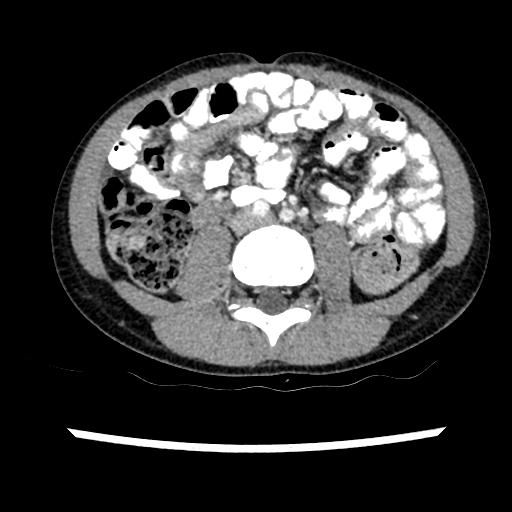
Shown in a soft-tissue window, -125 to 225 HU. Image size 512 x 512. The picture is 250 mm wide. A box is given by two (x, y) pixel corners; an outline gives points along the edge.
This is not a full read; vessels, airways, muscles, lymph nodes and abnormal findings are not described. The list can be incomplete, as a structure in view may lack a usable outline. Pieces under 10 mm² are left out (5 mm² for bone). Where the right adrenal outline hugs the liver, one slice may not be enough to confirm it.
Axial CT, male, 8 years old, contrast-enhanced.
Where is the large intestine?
Outline (111, 175) (117, 175) (129, 190) (138, 195) (150, 194) (160, 202) (184, 197) (189, 203) (195, 222) (193, 241) (179, 278) (163, 293) (138, 286) (126, 268) (114, 261) (108, 252) (104, 219) (97, 200) (101, 181); outline (379, 232) (389, 232) (400, 243) (417, 247) (421, 254) (421, 263) (409, 278) (392, 290) (382, 295) (371, 296) (363, 293) (354, 281) (350, 266) (350, 253) (357, 246) (367, 246).
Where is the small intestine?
Outline (252, 71) (290, 74) (326, 85) (353, 88) (396, 107) (411, 127) (427, 139) (441, 174) (445, 222) (433, 247) (423, 253) (417, 245) (400, 241) (387, 229) (376, 232) (367, 243) (361, 244) (341, 224) (319, 225) (312, 219) (305, 198) (318, 180) (327, 179) (351, 193) (357, 193) (367, 181) (374, 151) (393, 144) (375, 137) (364, 150) (351, 154) (341, 166) (330, 166) (323, 158) (322, 144) (344, 121) (343, 115) (305, 141) (289, 180) (288, 193) (282, 200) (271, 203) (260, 197) (235, 211) (227, 220) (202, 227) (197, 225) (197, 210) (229, 198) (230, 191) (240, 184) (253, 185) (256, 182) (254, 160) (239, 148) (232, 145) (226, 148) (234, 159) (228, 182) (211, 190) (197, 203) (185, 195) (160, 200) (151, 193) (138, 193) (112, 170) (108, 154) (113, 143) (147, 103) (176, 90).
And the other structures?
- Skeleton: outline (278, 225) (296, 231) (306, 240) (314, 263) (311, 275) (297, 285) (244, 283) (236, 277) (231, 268) (237, 245) (251, 232); outline (243, 307) (253, 307) (268, 315) (277, 315) (286, 310) (299, 307) (308, 310) (310, 316) (307, 320) (294, 323) (286, 328) (278, 336) (276, 342) (271, 345) (268, 336) (261, 328) (251, 322) (239, 320) (234, 316) (234, 312)
- Outer skin contour: outline (227, 52) (263, 60) (292, 52) (313, 52) (338, 58) (406, 90) (436, 113) (456, 135) (471, 158) (485, 194) (489, 213) (489, 254) (483, 278) (471, 302) (442, 332) (393, 357) (344, 373) (220, 377) (193, 373) (141, 355) (105, 335) (76, 308) (58, 276) (51, 243) (56, 193) (76, 147) (95, 121) (134, 88) (188, 60)